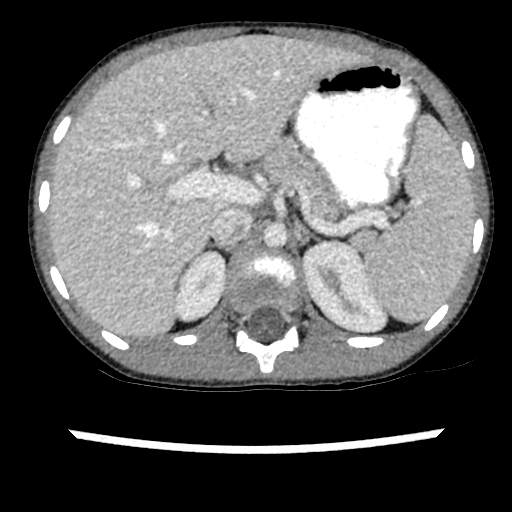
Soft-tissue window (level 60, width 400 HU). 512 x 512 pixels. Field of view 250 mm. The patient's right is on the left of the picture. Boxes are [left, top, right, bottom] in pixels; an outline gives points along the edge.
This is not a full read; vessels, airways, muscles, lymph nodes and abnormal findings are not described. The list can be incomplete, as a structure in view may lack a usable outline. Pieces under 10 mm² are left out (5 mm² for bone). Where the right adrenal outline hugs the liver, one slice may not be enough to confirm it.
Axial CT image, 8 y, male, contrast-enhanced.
Structures:
| Organ or tissue | Where |
|---|---|
| Liver | outline 249,36 277,36 324,44 364,54 373,61 330,69 316,76 297,102 279,139 258,158 237,163 228,150 223,150 166,184 165,194 169,199 209,200 214,205 215,215 207,228 205,243 179,274 173,294 170,329 156,335 126,335 112,331 79,305 58,265 51,229 51,188 56,155 89,100 132,64 169,50 |
| Right kidney | outline 208,251 218,252 225,262 225,278 220,297 215,306 203,317 193,321 183,321 175,313 175,300 181,276 198,255 |
| Vertebral canal | outline 260,308 274,309 277,311 281,318 281,332 273,340 258,340 250,332 248,323 249,320 251,316 |
| Pancreas | outline 288,136 292,137 293,147 311,161 327,181 339,209 335,220 312,214 310,193 306,183 301,179 295,180 290,187 284,187 274,184 267,177 262,164 264,157 283,138; outline 362,230 373,230 377,233 377,239 374,245 366,252 359,250 349,241 352,236 |
| Stomach | outline 376,62 409,75 419,89 420,106 396,195 382,205 345,213 324,172 296,140 292,116 307,89 322,74 |
| Left kidney | outline 328,240 341,241 357,252 369,287 387,314 386,323 381,329 372,332 344,329 326,317 313,301 306,286 302,261 307,249 |
| Left adrenal | [305, 229, 320, 241] |
| Spleen | outline 425,113 441,124 459,153 473,197 475,219 467,261 455,288 427,317 416,323 407,323 392,316 375,296 363,256 373,249 384,232 410,210 424,203 421,195 411,197 407,193 405,176 418,120 |
| Bone | [38, 182, 49, 210]; [50, 267, 67, 296]; [54, 118, 69, 142]; [102, 331, 127, 349]; [175, 335, 195, 345]; outline 292,328 296,331 297,334 296,346 289,351 282,351 279,353 274,360 272,369 268,372 265,372 260,368 260,364 253,354 246,351 242,351 236,342 238,334 240,332 244,332 250,339 263,345 269,345 282,339; outline 264,257 279,258 288,263 293,270 293,278 286,282 284,280 279,279 275,275 263,273 256,270 254,268 253,262 259,258; [349, 337, 381, 347]; [426, 306, 447, 329]; [462, 143, 473, 167]; [473, 221, 483, 249] |
| Body surface (skin) | outline 224,21 330,24 383,38 424,64 447,87 470,118 485,154 493,192 493,235 489,256 475,295 461,319 441,341 408,368 382,379 334,385 223,388 157,385 123,375 100,361 72,335 49,302 36,273 28,236 32,166 48,120 76,83 99,60 122,44 159,30 |